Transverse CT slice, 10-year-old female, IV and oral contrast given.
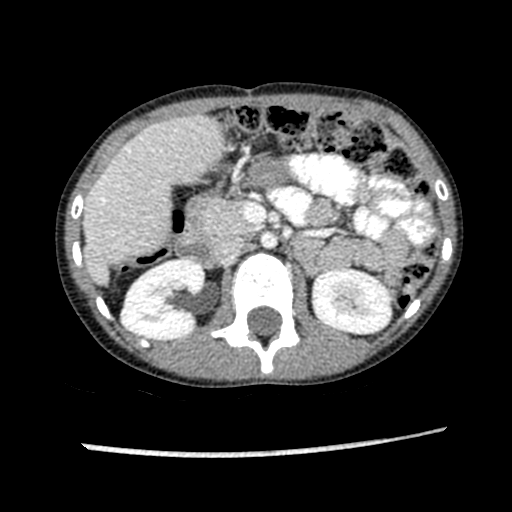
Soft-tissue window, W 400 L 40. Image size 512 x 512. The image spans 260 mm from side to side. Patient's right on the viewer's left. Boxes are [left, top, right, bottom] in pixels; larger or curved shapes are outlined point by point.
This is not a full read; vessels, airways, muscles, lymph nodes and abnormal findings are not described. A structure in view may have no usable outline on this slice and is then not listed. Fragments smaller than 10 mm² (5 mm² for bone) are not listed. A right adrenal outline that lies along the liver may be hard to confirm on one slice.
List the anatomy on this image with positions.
Liver at outline 198,114 209,116 222,125 226,144 223,157 196,181 171,186 170,222 164,240 151,249 110,265 108,284 97,285 82,252 86,244 83,228 86,194 116,152 132,136 152,124; 33.8 cm². The large intestine is at outline 163,245 168,245 171,248 171,253 160,261 147,267 132,269 126,272 117,272 115,270 115,268 123,262 135,256 148,254; [172, 208, 185, 234]; outline 248,103 298,109 344,109 377,118 410,151 427,180 429,193 421,195 393,176 375,173 340,155 294,152 270,139 255,137 225,123 223,112 226,108; outline 439,234 441,236 439,252 429,275 409,305 402,311 398,310 393,303 394,285 404,262 416,251 433,242; 28.8 cm². Right kidney at outline 176,259 191,260 203,270 203,284 198,292 175,290 168,302 173,307 193,315 193,331 180,338 158,340 124,327 121,312 131,284 151,268; 12.2 cm². The duodenum is at outline 212,189 217,189 218,191 205,204 202,215 202,228 216,265 211,268 206,268 192,259 178,256 175,251 175,245 186,229 187,202 192,197; 4.6 cm². The pancreas is at [203, 198, 252, 235]; 3.7 cm². Spinal canal: [248, 306, 279, 332]. The stomach is at [248, 158, 287, 187]; 2.5 cm². Small intestine at outline 291,154 338,156 368,174 398,181 434,207 438,218 437,235 419,247 412,245 391,279 358,264 341,265 308,275 292,251 293,238 304,236 328,240 352,236 355,208 344,207 334,221 324,225 297,226 287,221 264,191 289,179 282,158; 34.4 cm². Left kidney: outline 340,268 366,273 386,288 391,302 391,318 382,329 368,334 347,333 325,324 316,316 311,299 314,281 323,272; 11.2 cm². Bones: [72, 196, 82, 217]; [72, 242, 81, 264]; [96, 298, 109, 317]; outline 257,254 274,257 289,271 291,316 293,328 299,339 294,345 281,347 275,352 271,360 272,369 268,373 262,371 260,358 251,347 233,346 224,337 212,335 212,332 225,328 234,321 236,309 232,291 236,275 240,266 with a hole 258,305 271,306 282,316 279,337 265,351 257,342 247,337 247,313; [406, 300, 419, 317]; [436, 180, 447, 199]; [442, 238, 451, 259]. The skin surface is at outline 273,82 318,83 371,92 398,106 422,129 444,160 459,195 463,242 453,280 433,314 411,340 382,362 345,379 307,386 198,388 139,371 111,355 95,340 64,291 55,249 56,215 64,187 99,135 133,108 158,96 193,86 222,84 248,87.